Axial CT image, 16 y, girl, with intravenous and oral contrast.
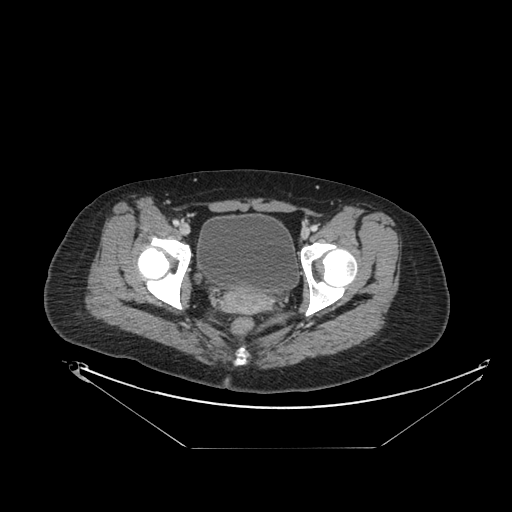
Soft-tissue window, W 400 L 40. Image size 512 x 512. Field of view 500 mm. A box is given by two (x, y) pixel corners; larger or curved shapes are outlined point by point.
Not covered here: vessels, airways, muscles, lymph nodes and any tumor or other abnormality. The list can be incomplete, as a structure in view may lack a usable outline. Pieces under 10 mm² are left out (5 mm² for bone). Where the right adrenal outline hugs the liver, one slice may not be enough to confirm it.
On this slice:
Right femoral head at outline (149, 248) (163, 254) (168, 263) (167, 270) (157, 278) (149, 278) (145, 276) (138, 266) (138, 259) (140, 255); 6.8 cm². The gonad (ovary) is at (194, 273)-(202, 283). Urinary bladder at outline (236, 214) (268, 215) (286, 228) (298, 270) (298, 281) (289, 291) (274, 295) (244, 285) (219, 287) (200, 271) (196, 254) (202, 226) (210, 218); 64.9 cm². The uterus and cervix are at outline (238, 287) (252, 288) (266, 294) (270, 299) (269, 308) (266, 311) (254, 314) (242, 314) (225, 310) (221, 302) (222, 295) (226, 291); 10.7 cm². Rectum: outline (242, 316) (251, 318) (253, 322) (253, 327) (246, 334) (236, 336) (231, 332) (230, 324) (234, 319); 3.7 cm². Left femoral head: outline (334, 250) (343, 250) (351, 255) (356, 263) (356, 272) (354, 277) (344, 285) (333, 285) (327, 282) (324, 278) (325, 269) (323, 260); 9.4 cm². The other bones are at (137, 270)-(146, 280); outline (155, 237) (158, 239) (173, 239) (189, 247) (190, 258) (179, 288) (179, 301) (181, 304) (180, 309) (157, 298) (147, 288) (147, 282) (150, 279) (159, 280) (164, 278) (169, 273) (173, 275) (175, 274) (180, 262) (163, 247) (152, 244) (152, 240); outline (241, 348) (243, 349) (242, 352) (247, 356) (247, 362) (235, 365) (234, 361) (237, 358) (236, 354) (239, 352); outline (314, 243) (328, 243) (334, 246) (331, 249) (326, 250) (319, 257) (312, 261) (313, 265) (311, 268) (311, 274) (314, 280) (316, 282) (325, 281) (333, 286) (341, 286) (344, 291) (342, 296) (334, 302) (307, 315) (306, 311) (309, 305) (310, 287) (308, 285) (307, 278) (302, 266) (300, 254) (304, 247) (310, 246). The skin surface is at outline (236, 169) (290, 172) (347, 184) (381, 196) (413, 215) (431, 237) (447, 283) (449, 316) (439, 339) (427, 350) (361, 379) (314, 391) (262, 395) (211, 387) (168, 375) (131, 359) (74, 345) (53, 329) (44, 310) (48, 268) (68, 228) (83, 208) (104, 192) (131, 182) (202, 170).